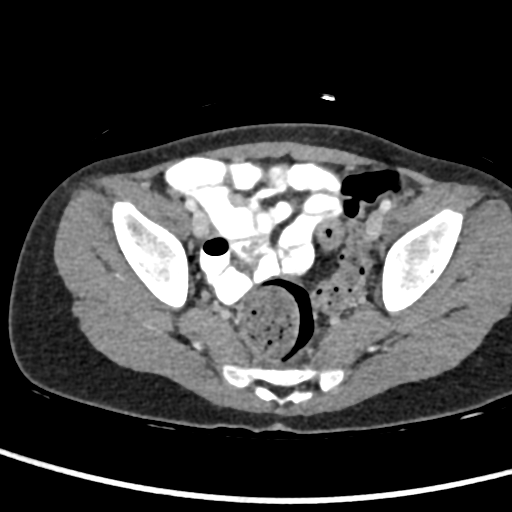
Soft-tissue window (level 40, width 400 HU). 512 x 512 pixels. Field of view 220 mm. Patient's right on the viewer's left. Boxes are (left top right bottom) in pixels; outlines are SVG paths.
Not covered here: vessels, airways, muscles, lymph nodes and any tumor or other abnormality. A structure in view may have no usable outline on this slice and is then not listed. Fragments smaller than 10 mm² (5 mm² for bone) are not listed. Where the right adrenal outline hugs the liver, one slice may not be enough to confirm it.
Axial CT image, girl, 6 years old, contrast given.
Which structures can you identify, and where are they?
| Structure | Location |
|---|---|
| Small intestine | outline M189 156L251 163L263 169L275 164L312 163L333 173L337 177L340 214L325 217L313 227L310 237L314 257L309 268L302 274L275 273L262 277L235 302L223 303L207 282L200 264V245L212 230L211 222L193 198L176 192L165 179V172L170 166Z |
| Large intestine | outline M372 168L397 169L403 177L405 193L399 199L384 196L374 204L365 206L361 223L370 243L372 258L366 283L339 314L330 315L317 308L314 288L338 269V254L345 245L342 243L325 252L316 239V227L329 218L342 223L345 221L341 212L340 179L349 172Z |
| Rectum | outline M273 276H287L303 284L311 294L315 311L316 330L312 341L295 360L282 365L257 359L244 343L237 325V310L243 296L256 283Z |
| Skeleton | outline M117 202H129L181 244L187 262L188 286L185 301L180 306L169 305L158 298L126 259L114 229L112 211Z; outline M225 366H232L239 369H260L279 371L311 370L314 372V374L307 379L292 384L273 383L265 379L250 376V380L247 384L242 387H239L230 383L225 377Z; (256 388 311 403); (320 371 343 390); outline M445 209L462 216L458 236L445 267L416 300L400 310L390 311L385 306L382 294V277L388 252L400 238Z |
| Outer skin contour | outline M276 122L324 123L362 130L424 154L477 168L510 183L509 398L468 415L382 429L323 434L253 432L145 421L55 395L35 385L22 372L9 339L12 281L28 229L41 205L58 185L81 168L105 158L203 132Z |